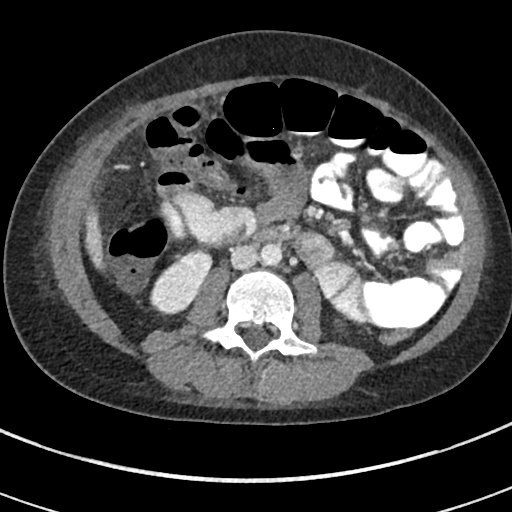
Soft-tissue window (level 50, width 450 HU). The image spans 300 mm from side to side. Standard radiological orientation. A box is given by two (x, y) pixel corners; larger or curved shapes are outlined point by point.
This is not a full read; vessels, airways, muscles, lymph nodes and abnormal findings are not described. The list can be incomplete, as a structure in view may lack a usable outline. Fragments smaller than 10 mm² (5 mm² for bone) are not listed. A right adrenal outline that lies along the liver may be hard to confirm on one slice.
CT, axial slice, boy, 7 years old, contrast given.
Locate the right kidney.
Outline (197, 250) (207, 252) (212, 258) (212, 265) (189, 305) (183, 311) (175, 314) (156, 310) (149, 303) (148, 296) (157, 277) (176, 258).
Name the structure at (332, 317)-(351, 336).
Left kidney.
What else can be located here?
- Liver: (83, 200)-(105, 273)
- Small bowel: outline (283, 77) (316, 80) (367, 100) (418, 130) (429, 142) (429, 155) (444, 166) (459, 206) (465, 257) (455, 287) (437, 312) (424, 323) (415, 327) (385, 327) (347, 318) (329, 301) (307, 265) (280, 241) (246, 241) (226, 247) (205, 248) (189, 239) (173, 236) (152, 185) (152, 178) (159, 169) (186, 172) (194, 180) (195, 190) (212, 201) (215, 209) (224, 205) (253, 206) (269, 197) (267, 187) (253, 172) (239, 163) (220, 158) (205, 144) (201, 133) (208, 121) (220, 111) (221, 97) (227, 89) (246, 82) with a hole (319, 133) (324, 133) (335, 145) (352, 148) (363, 144) (371, 157) (382, 157) (395, 176) (378, 166) (369, 168) (364, 174) (367, 188) (379, 201) (397, 203) (411, 188) (418, 198) (443, 214) (440, 218) (412, 223) (400, 240) (381, 224) (366, 224) (360, 228) (368, 249) (376, 259) (399, 249) (417, 252) (430, 243) (446, 242) (450, 250) (442, 256) (428, 259) (424, 277) (391, 282) (367, 281) (336, 253) (329, 240) (298, 220) (308, 199) (342, 212) (355, 209) (346, 172) (358, 158) (351, 152) (339, 151) (324, 163) (310, 167) (303, 154) (301, 139)
- Large bowel: outline (151, 215) (157, 215) (163, 219) (167, 226) (169, 240) (146, 285) (138, 294) (133, 295) (123, 291) (112, 281) (105, 261) (106, 241) (112, 231) (122, 224); outline (190, 102) (199, 104) (208, 111) (207, 120) (193, 132) (195, 138) (222, 164) (234, 181) (249, 188) (251, 194) (247, 198) (241, 199) (231, 193) (220, 191) (183, 168) (162, 165) (149, 151) (143, 135) (147, 122); (378, 328)-(414, 346)
- Bone: outline (258, 271) (273, 274) (288, 287) (294, 308) (291, 330) (301, 341) (313, 345) (315, 352) (294, 355) (270, 349) (253, 359) (239, 346) (226, 348) (218, 340) (213, 341) (205, 336) (207, 332) (222, 328) (227, 323) (229, 310) (226, 300) (231, 286) (243, 275) with a hole (250, 319) (257, 324) (264, 320) (272, 322) (280, 329) (281, 335) (254, 353) (234, 331) (234, 326) (239, 321)
- Body surface (skin): outline (248, 30) (320, 34) (356, 44) (387, 58) (419, 80) (449, 110) (484, 159) (510, 214) (510, 326) (484, 361) (450, 390) (422, 403) (373, 417) (331, 423) (239, 425) (166, 421) (122, 411) (74, 393) (48, 376) (18, 339) (1, 293) (1, 245) (20, 188) (40, 154) (74, 115) (131, 73) (197, 42)